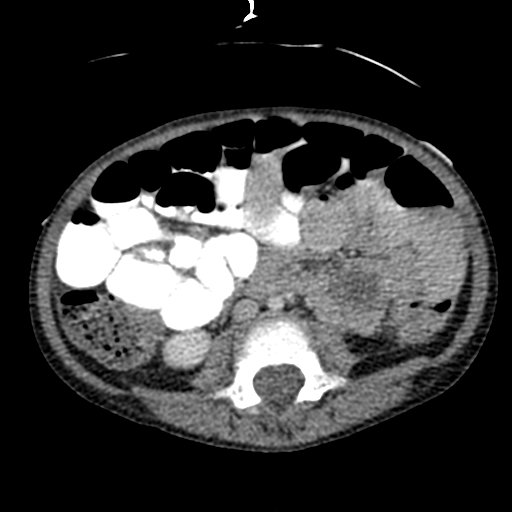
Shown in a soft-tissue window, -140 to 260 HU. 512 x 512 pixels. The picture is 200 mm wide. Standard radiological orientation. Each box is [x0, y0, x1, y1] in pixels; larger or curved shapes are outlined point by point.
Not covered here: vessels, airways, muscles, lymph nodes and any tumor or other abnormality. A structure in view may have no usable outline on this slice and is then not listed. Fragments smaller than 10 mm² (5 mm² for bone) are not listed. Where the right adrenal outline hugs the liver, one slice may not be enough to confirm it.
Transverse CT slice, 3 y, girl, IV and oral contrast given.
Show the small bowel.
Outline 257,117 301,117 338,122 377,134 417,155 441,178 457,202 467,244 464,282 448,292 392,295 374,329 358,331 319,315 292,293 252,296 239,289 232,292 212,321 179,329 164,322 151,309 126,301 104,287 73,288 59,280 54,258 61,232 77,201 106,166 136,150 203,126.
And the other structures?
Large bowel: outline 57,288 98,291 152,317 162,331 156,349 143,364 129,370 110,367 88,355 69,338 62,326 55,301; outline 452,294 457,294 455,305 443,327 433,337 417,344 403,345 395,341 386,331 386,315 388,307 394,299
Right kidney: outline 186,331 205,332 210,340 209,346 202,360 196,365 186,368 173,367 164,359 164,345 170,337
Bone: outline 278,322 287,322 295,326 306,340 307,347 315,354 321,369 330,377 336,375 343,378 344,383 325,390 316,400 300,401 298,394 305,383 305,376 293,363 283,362 263,366 254,374 252,385 260,399 257,403 241,408 236,406 229,396 219,396 217,393 234,383 239,369 237,363 240,357 246,355 246,343 252,334 258,328 272,328
Body surface (skin): outline 295,106 350,112 405,132 441,154 477,201 495,250 497,299 487,336 467,370 436,397 396,417 336,441 283,453 226,449 177,437 111,413 73,391 44,358 34,335 28,305 28,280 36,241 48,215 66,189 93,166 163,126 223,110